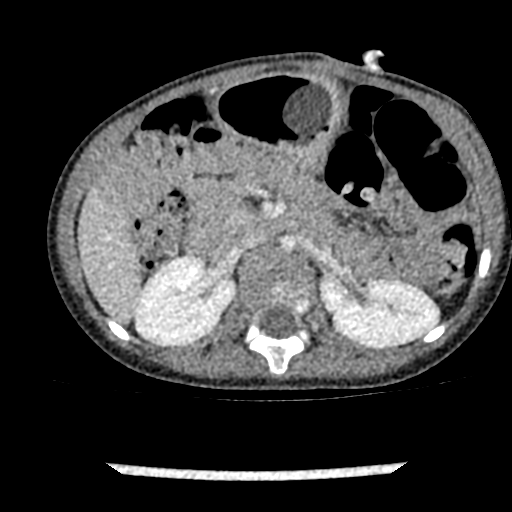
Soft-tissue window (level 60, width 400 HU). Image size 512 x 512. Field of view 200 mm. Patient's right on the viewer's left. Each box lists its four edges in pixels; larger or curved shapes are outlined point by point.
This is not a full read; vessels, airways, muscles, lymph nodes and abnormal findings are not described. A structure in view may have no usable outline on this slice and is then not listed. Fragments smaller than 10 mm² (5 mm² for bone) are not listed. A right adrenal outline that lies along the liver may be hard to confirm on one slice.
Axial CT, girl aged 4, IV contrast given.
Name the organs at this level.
Spinal canal, liver, stomach, pancreas, duodenum, small intestine, large intestine, right kidney and left kidney.
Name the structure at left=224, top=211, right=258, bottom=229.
Pancreas.
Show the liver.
Outline (92, 187) (117, 213) (127, 234) (138, 293) (133, 312) (126, 323) (115, 319) (100, 304) (82, 266) (77, 239) (78, 223) (84, 201).
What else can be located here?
- Spinal canal: left=261, top=304, right=294, bottom=334
- Stomach: outline (282, 71) (310, 72) (328, 77) (341, 91) (339, 125) (316, 173) (302, 169) (281, 153) (235, 135) (216, 117) (214, 103) (224, 87) (252, 76)
- Duodenum: outline (275, 217) (286, 217) (290, 222) (287, 227) (278, 234) (274, 236) (266, 236) (258, 233) (250, 233) (238, 241) (215, 261) (208, 261) (201, 256) (201, 252) (205, 245) (216, 236) (241, 226)
- Small intestine: outline (229, 141) (281, 156) (321, 183) (347, 206) (335, 209) (333, 214) (342, 229) (352, 232) (380, 236) (398, 234) (384, 218) (364, 214) (380, 200) (390, 176) (419, 211) (431, 215) (463, 207) (473, 189) (480, 210) (479, 242) (470, 221) (454, 219) (439, 233) (437, 271) (427, 288) (389, 277) (362, 280) (347, 264) (328, 253) (298, 227) (281, 198) (246, 196) (243, 199) (246, 207) (230, 214) (219, 232) (197, 253) (190, 254) (183, 242) (193, 206) (189, 193) (183, 187) (169, 187) (125, 222) (96, 183) (100, 168) (120, 148) (131, 161) (170, 173) (185, 164) (192, 150) (207, 149)
- Large intestine: outline (171, 188) (183, 190) (190, 203) (190, 213) (179, 248) (177, 253) (161, 266) (148, 272) (142, 272) (135, 262) (127, 229) (128, 224) (137, 214) (152, 205); outline (182, 95) (203, 98) (211, 115) (226, 131) (226, 138) (208, 147) (192, 146) (184, 162) (174, 170) (156, 169) (135, 161) (130, 156) (129, 148) (140, 119) (162, 102); outline (361, 83) (380, 86) (416, 101) (442, 128) (455, 146) (470, 184) (461, 206) (436, 213) (424, 212) (390, 169) (386, 171) (379, 198) (363, 209) (346, 204) (325, 186) (322, 167) (342, 127) (348, 90); outline (455, 221) (465, 221) (472, 226) (478, 249) (477, 265) (469, 280) (462, 287) (452, 293) (440, 294) (434, 292) (431, 287) (439, 271) (439, 240) (443, 230)
- Right kidney: outline (184, 256) (194, 256) (203, 262) (205, 272) (194, 288) (200, 296) (205, 298) (224, 278) (231, 278) (235, 282) (235, 292) (216, 324) (204, 335) (182, 345) (157, 344) (145, 339) (136, 327) (140, 296) (152, 275)
- Left kidney: outline (325, 276) (334, 279) (362, 307) (369, 300) (367, 285) (370, 282) (393, 280) (412, 285) (433, 300) (439, 311) (439, 320) (424, 334) (400, 345) (375, 346) (362, 343) (340, 331) (334, 324) (320, 290) (320, 278)
- Bones: left=108, top=321, right=129, bottom=340; outline (252, 325) (255, 326) (261, 334) (275, 339) (284, 339) (291, 336) (299, 337) (300, 332) (302, 331) (305, 333) (306, 338) (302, 340) (303, 349) (294, 354) (288, 360) (287, 366) (282, 373) (275, 373) (271, 371) (267, 359) (259, 352) (250, 348) (250, 343) (246, 340) (246, 338); left=424, top=325, right=444, bottom=342; left=479, top=249, right=490, bottom=277
- Skin surface: outline (295, 52) (318, 52) (354, 66) (363, 65) (383, 74) (396, 74) (447, 96) (464, 110) (485, 144) (510, 204) (507, 209) (511, 239) (510, 280) (483, 320) (454, 351) (426, 371) (390, 385) (329, 391) (221, 391) (155, 379) (126, 367) (101, 349) (76, 322) (52, 274) (47, 222) (62, 170) (83, 139) (124, 106) (204, 68) (246, 58)